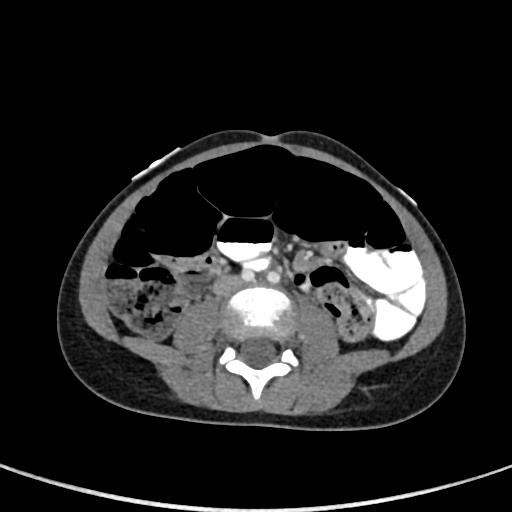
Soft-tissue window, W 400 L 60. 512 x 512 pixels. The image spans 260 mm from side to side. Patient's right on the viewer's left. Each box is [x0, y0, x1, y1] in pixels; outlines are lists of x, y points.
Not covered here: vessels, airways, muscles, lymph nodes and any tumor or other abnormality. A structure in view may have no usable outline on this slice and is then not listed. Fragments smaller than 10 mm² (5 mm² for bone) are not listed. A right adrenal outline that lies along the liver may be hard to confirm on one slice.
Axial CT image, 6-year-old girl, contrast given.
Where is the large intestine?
Outline 266,143 285,146 297,153 330,162 374,185 383,195 383,200 368,230 344,241 308,243 280,231 268,218 231,216 224,212 213,240 215,267 203,294 189,302 175,328 164,339 154,340 129,329 110,311 104,298 103,284 108,257 135,203 175,168 190,166 193,169 196,163 220,154; outline 323,263 340,267 371,310 373,329 359,341 349,342 340,337 332,318 317,299 309,283 297,287 292,283 292,276 295,273 307,271.
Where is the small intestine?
Outline 227,218 261,219 273,224 275,228 275,241 270,249 270,264 266,269 253,271 245,268 220,250 215,240 222,222; [300, 285, 309, 293]; outline 386,200 397,211 411,239 425,279 425,300 417,321 404,335 389,341 374,335 374,311 362,292 376,299 385,296 357,277 343,261 325,256 319,250 322,244 346,243 365,236.
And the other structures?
Bones: outline 229,348 234,352 235,357 238,360 255,370 260,370 272,364 280,362 282,360 282,355 288,350 294,356 296,363 294,365 291,365 285,374 271,377 264,384 259,396 255,397 249,382 243,376 230,371 222,363 221,358 225,351; [231, 288, 288, 326]
Skin surface: outline 227,130 248,131 266,137 308,131 332,138 355,152 404,192 433,227 457,276 466,330 463,354 455,376 444,393 425,410 393,425 348,431 198,423 119,407 92,392 70,369 58,339 57,304 66,267 84,233 103,208 142,170 182,146